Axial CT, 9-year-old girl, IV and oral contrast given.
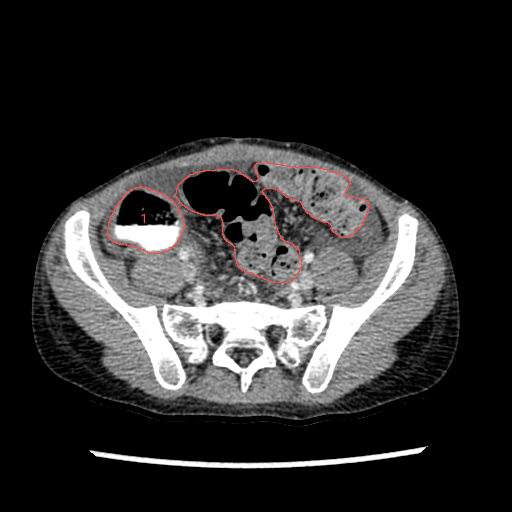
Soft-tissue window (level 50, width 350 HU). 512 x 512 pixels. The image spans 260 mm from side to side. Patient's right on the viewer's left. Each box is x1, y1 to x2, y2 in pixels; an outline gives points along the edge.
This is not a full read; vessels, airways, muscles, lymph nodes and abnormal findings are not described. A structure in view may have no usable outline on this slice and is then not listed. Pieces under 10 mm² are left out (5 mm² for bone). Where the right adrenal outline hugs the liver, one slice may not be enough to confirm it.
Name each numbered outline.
1: large intestine
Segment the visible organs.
Large intestine: outline [140, 186, 167, 196, 182, 215, 183, 231, 177, 242, 166, 251, 149, 253, 137, 247, 116, 243, 108, 237, 108, 222, 115, 207, 129, 190]; outline [256, 163, 331, 170, 349, 179, 345, 191, 347, 196, 363, 198, 369, 203, 362, 225, 350, 236, 341, 237, 331, 230, 329, 223, 307, 213, 299, 201, 274, 188, 265, 188, 262, 191, 273, 208, 280, 236, 299, 249, 301, 267, 287, 282, 270, 281, 242, 270, 236, 263, 234, 247, 223, 237, 221, 218, 216, 214, 194, 212, 175, 196, 176, 188, 184, 178, 204, 170, 233, 169, 255, 181, 258, 178, 254, 167]; about 40.6 cm² on this slice
Skeleton: outline [82, 210, 89, 215, 88, 238, 91, 251, 111, 288, 129, 306, 143, 308, 152, 305, 156, 308, 164, 336, 174, 350, 185, 375, 178, 388, 166, 388, 157, 380, 150, 357, 134, 329, 70, 265, 65, 252, 65, 224]; outline [224, 302, 267, 304, 283, 310, 322, 305, 326, 320, 310, 344, 297, 346, 299, 361, 291, 367, 286, 367, 278, 355, 281, 345, 286, 343, 289, 328, 271, 323, 258, 329, 273, 354, 275, 364, 257, 369, 243, 391, 242, 372, 213, 361, 215, 352, 229, 333, 221, 324, 205, 322, 201, 325, 205, 356, 201, 361, 190, 361, 192, 352, 188, 350, 191, 348, 172, 338, 162, 318, 165, 304, 185, 307, 201, 304, 207, 308] with a hole [243, 337, 254, 339, 263, 350, 245, 369, 240, 368, 224, 351, 231, 345, 227, 341]; outline [404, 214, 417, 221, 414, 258, 409, 273, 399, 287, 354, 332, 340, 354, 326, 386, 318, 392, 309, 391, 303, 383, 304, 374, 314, 351, 324, 340, 334, 306, 359, 307, 374, 294, 393, 258, 398, 239, 398, 220]
Outer skin contour: outline [211, 137, 255, 137, 315, 146, 357, 166, 428, 217, 451, 260, 459, 303, 457, 347, 447, 371, 437, 383, 425, 391, 372, 409, 311, 419, 167, 416, 97, 397, 62, 379, 46, 365, 32, 332, 31, 297, 38, 254, 54, 221, 74, 200, 128, 168, 180, 144]